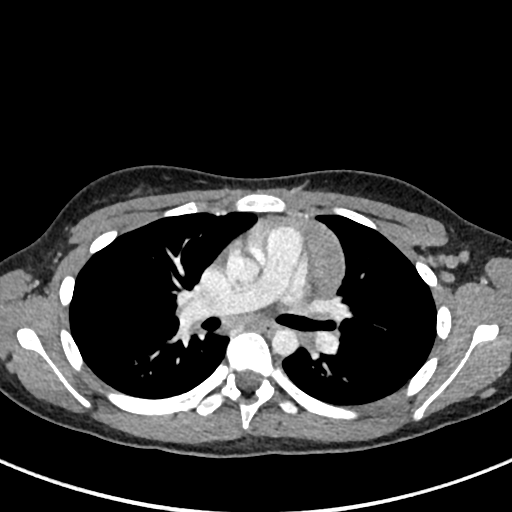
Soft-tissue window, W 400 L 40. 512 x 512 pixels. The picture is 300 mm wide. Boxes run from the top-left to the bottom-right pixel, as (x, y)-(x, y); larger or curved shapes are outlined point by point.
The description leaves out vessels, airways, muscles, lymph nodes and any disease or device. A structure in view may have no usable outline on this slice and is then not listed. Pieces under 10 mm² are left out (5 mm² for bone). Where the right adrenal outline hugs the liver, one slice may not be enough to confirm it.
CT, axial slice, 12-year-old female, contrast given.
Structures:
| Structure | Location |
|---|---|
| Right lung | outline (232, 212) (246, 214) (246, 227) (219, 252) (191, 288) (176, 283) (174, 314) (178, 326) (170, 340) (180, 340) (184, 347) (192, 337) (203, 340) (207, 333) (203, 323) (215, 318) (219, 322) (215, 333) (227, 338) (221, 361) (195, 386) (166, 397) (131, 395) (105, 382) (85, 362) (70, 328) (70, 304) (76, 278) (82, 268) (94, 254) (119, 236) (156, 220) (198, 213) (225, 216) with a hole (174, 257) (180, 259) (182, 275) (173, 261) |
| Right breast | outline (147, 181) (154, 181) (161, 184) (164, 188) (164, 191) (159, 195) (128, 199) (100, 207) (90, 206) (93, 199) (104, 193) (125, 186) |
| Spinal canal | (236, 372)-(260, 391) |
| Esophagus | (246, 320)-(276, 337) |
| Thymus | outline (273, 214) (315, 220) (327, 227) (336, 236) (343, 257) (344, 274) (331, 296) (325, 297) (321, 295) (316, 288) (312, 274) (310, 247) (304, 233) (292, 223) (267, 224) (264, 220) |
| Left lung | (278, 314)-(335, 329); outline (321, 216) (341, 216) (378, 232) (411, 263) (427, 285) (435, 306) (435, 336) (421, 366) (396, 390) (363, 403) (333, 403) (314, 397) (301, 389) (283, 366) (286, 358) (301, 349) (312, 360) (318, 360) (322, 355) (334, 356) (340, 347) (339, 326) (354, 315) (338, 292) (346, 275) (344, 250) (337, 235) (320, 220) |
| Bones | outline (22, 328) (28, 328) (35, 333) (41, 346) (51, 362) (57, 368) (65, 380) (89, 403) (88, 406) (81, 403) (73, 395) (58, 377) (53, 368) (38, 352) (32, 349) (27, 349) (20, 344) (17, 338) (17, 332); (59, 276)-(74, 305); outline (62, 330) (66, 331) (71, 336) (78, 349) (81, 357) (81, 364) (78, 370) (72, 366) (66, 357) (60, 336); outline (111, 231) (114, 231) (116, 233) (115, 237) (105, 246) (96, 251) (91, 252) (90, 246) (92, 243) (101, 235); outline (220, 365) (227, 367) (228, 375) (233, 374) (235, 386) (240, 393) (235, 399) (232, 399) (221, 392) (227, 383) (226, 376) (197, 404) (200, 405) (203, 401) (214, 395) (221, 397) (220, 404) (205, 415) (198, 413) (196, 406) (168, 414) (139, 414) (122, 409) (109, 398) (110, 394) (148, 400) (178, 396) (198, 386); (165, 202)-(196, 215); outline (243, 333) (255, 333) (263, 339) (269, 352) (272, 368) (274, 370) (278, 369) (299, 390) (324, 404) (350, 411) (354, 416) (350, 418) (335, 418) (311, 412) (290, 395) (271, 374) (265, 376) (249, 368) (240, 370) (232, 368) (230, 370) (230, 362) (227, 355) (228, 346) (232, 338); (237, 194)-(284, 211); outline (265, 379) (273, 388) (273, 393) (268, 399) (258, 406) (249, 420) (248, 426) (245, 428) (242, 425) (240, 407) (241, 405) (251, 405) (258, 400) (256, 391); (281, 403)-(295, 412); (336, 208)-(375, 227); outline (432, 358) (436, 359) (436, 366) (430, 378) (418, 391) (411, 395) (408, 395) (408, 387) (412, 378); outline (493, 324) (495, 324) (498, 327) (498, 332) (496, 336) (492, 340) (479, 342) (472, 348) (463, 365) (451, 381) (427, 405) (421, 417) (416, 418) (414, 416) (416, 410) (441, 386) (465, 357) (470, 347) (473, 334) (476, 328) (479, 325); (416, 262)-(436, 286); (437, 307)-(451, 338) |
| Skin surface | outline (139, 165) (178, 166) (241, 178) (334, 169) (374, 172) (403, 180) (470, 222) (510, 238) (510, 402) (430, 433) (372, 449) (213, 458) (119, 445) (52, 423) (1, 395) (1, 259) (41, 235) (70, 199) (86, 185) (116, 170) |